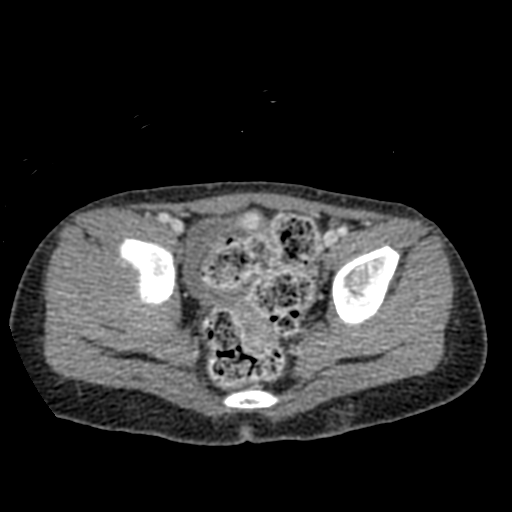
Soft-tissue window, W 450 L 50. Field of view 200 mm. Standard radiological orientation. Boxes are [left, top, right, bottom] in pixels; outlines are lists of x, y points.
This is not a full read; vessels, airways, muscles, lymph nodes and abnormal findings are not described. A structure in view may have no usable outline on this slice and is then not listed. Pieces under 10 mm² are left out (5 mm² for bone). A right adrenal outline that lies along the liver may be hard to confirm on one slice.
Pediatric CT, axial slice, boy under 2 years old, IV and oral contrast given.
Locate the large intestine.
Outline 250,207 258,207 269,218 282,211 305,214 315,222 320,232 315,299 297,330 289,337 280,337 268,319 238,288 217,289 198,276 198,264 216,238.
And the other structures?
- Urinary bladder: outline 232,215 233,218 230,222 216,235 199,258 194,273 201,283 214,290 226,292 236,289 266,319 274,336 252,326 234,306 228,303 219,302 210,306 202,303 192,295 183,282 182,265 190,225 194,221 207,216 227,217
- Rectum: outline 220,304 235,309 252,328 281,343 285,353 285,371 280,378 254,382 228,391 218,390 211,385 207,351 200,327 207,313
- Skeleton: outline 126,239 155,244 171,255 174,269 174,285 167,299 159,303 149,303 142,300 138,284 140,273 130,262 121,256 120,248; outline 250,390 259,390 265,392 276,398 277,400 266,407 236,407 228,406 225,403 225,400 232,394; outline 384,246 395,251 398,259 383,299 374,314 359,323 347,323 339,316 333,301 334,279 348,262
- Outer skin contour: outline 215,181 307,185 396,202 428,218 459,254 483,313 486,356 473,384 454,399 427,411 340,435 228,446 192,445 106,430 71,421 57,413 32,379 18,349 11,323 16,289 35,249 65,217 100,198 135,189